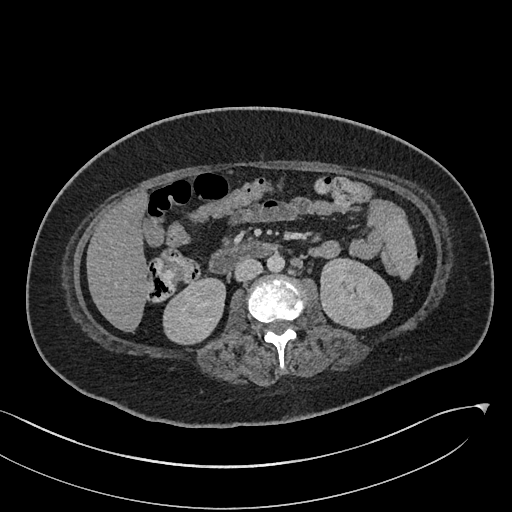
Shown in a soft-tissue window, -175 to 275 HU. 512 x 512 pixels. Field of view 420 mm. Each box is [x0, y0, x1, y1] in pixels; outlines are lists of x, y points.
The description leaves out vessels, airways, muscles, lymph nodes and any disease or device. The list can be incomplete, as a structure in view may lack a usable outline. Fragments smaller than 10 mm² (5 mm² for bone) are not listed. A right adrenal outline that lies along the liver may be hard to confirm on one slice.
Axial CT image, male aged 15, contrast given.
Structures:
- Spinal canal: outline 278,319 283,319 289,322 287,329 280,334 276,334 268,328 268,325 271,322
- Liver: outline 142,190 146,198 140,219 146,294 138,325 132,331 124,331 109,322 92,300 87,276 87,252 95,230 110,210 131,193
- Spleen: outline 395,217 404,218 409,223 416,249 415,267 405,280 400,277 398,268 386,245 386,233 391,221
- Duodenum: outline 254,241 277,244 278,246 272,253 268,255 247,257 241,259 227,272 214,273 208,270 210,258 217,251 225,247 237,246
- Small intestine: outline 200,172 221,174 228,180 230,191 218,199 207,200 192,195 187,203 175,203 173,208 166,213 161,244 157,247 150,246 146,242 142,229 142,218 148,194 179,178 190,182; outline 294,196 305,196 313,201 331,201 343,208 360,205 364,209 358,213 347,211 345,213 334,212 331,215 301,213 295,219 290,220 234,224 228,224 226,222 231,214 243,207 249,206 253,202 261,203 266,198 288,202; outline 332,239 336,240 339,243 341,249 339,255 328,259 320,256 312,256 308,253 307,249 309,247 319,246 323,242; outline 376,198 382,198 398,204 405,211 406,217 395,215 390,220 385,231 385,245 373,258 361,259 353,257 348,254 348,247 354,238 363,238 368,233 368,226 366,223 368,203
- Large intestine: outline 260,176 272,181 283,177 284,186 280,191 268,193 227,215 189,227 187,231 191,238 190,242 180,245 177,249 197,263 202,276 190,283 179,284 174,294 163,301 149,301 146,298 148,264 166,247 168,226 175,220 181,221 193,208 219,200 245,182; outline 326,175 343,176 350,180 357,180 370,184 375,189 375,194 368,201 354,203 348,207 344,207 336,203 329,194 318,193 314,190 314,181; outline 383,248 387,249 395,265 397,270 396,276 390,275 384,268 384,265 380,257 380,252; [417, 249, 424, 265]
- Right kidney: outline 210,277 220,280 225,286 225,301 219,321 213,330 199,342 182,344 172,341 167,337 163,327 163,316 167,304 192,283
- Left kidney: outline 337,258 360,262 387,283 392,294 392,307 390,314 383,321 358,329 337,323 326,314 320,297 321,272 327,262
- Bones: outline 275,280 287,282 294,287 302,304 301,310 292,319 277,317 270,321 261,321 250,312 248,305 249,299 257,287 264,284 271,284; outline 288,329 294,331 295,336 292,339 288,340 284,346 283,364 281,365 277,348 271,342 266,341 264,337 268,332 272,332 276,335 281,335
- Skin surface: outline 234,106 291,108 359,122 415,146 456,179 477,212 493,268 491,317 483,339 471,355 454,365 322,415 273,425 240,424 211,429 143,419 78,391 46,364 28,325 26,280 38,229 57,194 91,158 139,128 187,112